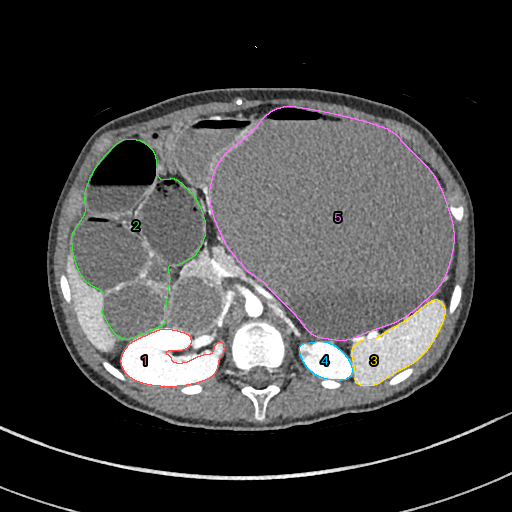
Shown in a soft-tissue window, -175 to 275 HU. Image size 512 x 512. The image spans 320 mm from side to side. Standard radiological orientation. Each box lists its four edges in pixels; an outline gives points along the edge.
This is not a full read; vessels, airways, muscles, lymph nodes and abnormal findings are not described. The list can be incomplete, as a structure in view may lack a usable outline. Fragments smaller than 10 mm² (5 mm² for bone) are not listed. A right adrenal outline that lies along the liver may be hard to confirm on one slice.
Axial CT image, girl aged 9, with contrast.
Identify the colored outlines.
1: right kidney
2: small intestine
3: spleen
4: left kidney
5: stomach
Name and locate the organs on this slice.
| Label | Position |
|---|---|
| Liver | outline (68, 256) (71, 257) (74, 269) (80, 279) (87, 286) (97, 290) (101, 294) (100, 314) (114, 340) (113, 347) (109, 351) (102, 351) (95, 347) (86, 336) (78, 320) (67, 274); about 7.7 cm² on this slice |
| Small intestine | outline (123, 139) (136, 139) (147, 144) (155, 154) (158, 176) (181, 182) (196, 198) (205, 220) (205, 236) (196, 254) (168, 267) (170, 279) (165, 323) (129, 339) (118, 337) (108, 325) (102, 314) (103, 294) (80, 275) (71, 244) (72, 232) (85, 211) (84, 193) (89, 177) (103, 156); about 67.1 cm² on this slice |
| Right kidney | outline (159, 329) (177, 330) (190, 336) (191, 343) (187, 348) (166, 352) (177, 363) (209, 354) (217, 342) (222, 342) (224, 350) (215, 373) (205, 380) (177, 386) (151, 385) (129, 377) (120, 362) (124, 349) (132, 341); about 15.6 cm² on this slice |
| Large intestine | outline (185, 119) (191, 120) (177, 134) (172, 145) (172, 159) (177, 171) (176, 173) (171, 175) (162, 175) (159, 172) (158, 157) (155, 150) (150, 144) (140, 138) (137, 134) (145, 130) (157, 128); about 5.0 cm² on this slice |
| Duodenum | outline (185, 277) (203, 277) (214, 280) (219, 284) (223, 293) (223, 304) (218, 318) (208, 330) (200, 334) (178, 329) (167, 322) (171, 289) (176, 281); outline (202, 119) (239, 119) (254, 123) (218, 158) (207, 183) (202, 186) (195, 186) (186, 179) (178, 168) (174, 158) (174, 146) (178, 137) (187, 127); about 22.8 cm² on this slice |
| Pancreas | outline (205, 248) (208, 251) (211, 265) (219, 275) (219, 281) (202, 275) (181, 274) (182, 268) (187, 263) (193, 260); outline (214, 245) (222, 247) (253, 281) (253, 283) (249, 283) (243, 278) (228, 272) (220, 266) (214, 259) (212, 250) (212, 247); about 4.9 cm² on this slice |
| Stomach | outline (283, 106) (334, 113) (387, 128) (435, 176) (453, 224) (451, 259) (438, 288) (398, 321) (346, 340) (317, 337) (262, 281) (242, 266) (225, 244) (209, 200) (214, 169) (223, 155) (266, 114); about 161.7 cm² on this slice |
| Spinal canal | left=249, top=366, right=269, bottom=387 |
| Left adrenal gland | outline (267, 303) (280, 309) (296, 327) (300, 335) (297, 336) (287, 323) (279, 317) (269, 307) |
| Left kidney | left=299, top=341, right=352, bottom=380; about 6.1 cm² on this slice |
| Spleen | outline (434, 299) (444, 305) (445, 314) (427, 350) (413, 363) (377, 384) (356, 383) (351, 356) (352, 347) (360, 340) (376, 338); about 16.2 cm² on this slice |
| Skeleton | left=60, top=276, right=70, bottom=301; left=104, top=362, right=124, bottom=379; left=182, top=385, right=201, bottom=394; left=232, top=323, right=284, bottom=369; outline (270, 385) (277, 386) (279, 388) (279, 391) (267, 401) (265, 413) (261, 419) (258, 419) (255, 414) (256, 412) (253, 401) (242, 392) (242, 389) (246, 386) (250, 386) (256, 390) (264, 390); left=322, top=381, right=339, bottom=388; left=390, top=369, right=412, bottom=384; left=450, top=207, right=463, bottom=219; left=450, top=286, right=461, bottom=312 |
| Outer skin contour | outline (219, 88) (311, 88) (350, 94) (392, 106) (420, 123) (457, 169) (469, 194) (473, 212) (475, 276) (471, 304) (447, 361) (430, 382) (410, 396) (374, 411) (265, 433) (242, 434) (181, 427) (125, 406) (93, 383) (70, 355) (52, 309) (46, 257) (54, 210) (78, 156) (92, 135) (117, 117) (182, 94) |